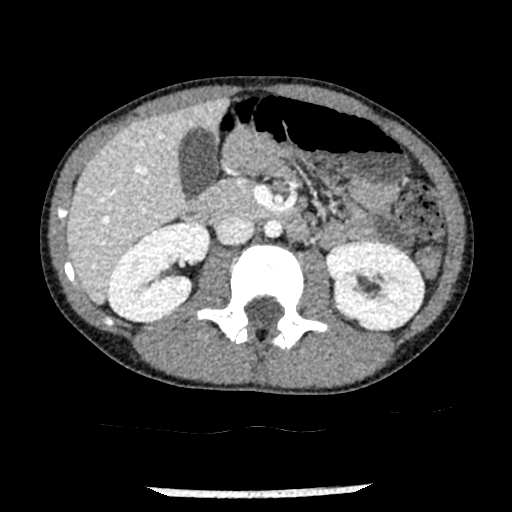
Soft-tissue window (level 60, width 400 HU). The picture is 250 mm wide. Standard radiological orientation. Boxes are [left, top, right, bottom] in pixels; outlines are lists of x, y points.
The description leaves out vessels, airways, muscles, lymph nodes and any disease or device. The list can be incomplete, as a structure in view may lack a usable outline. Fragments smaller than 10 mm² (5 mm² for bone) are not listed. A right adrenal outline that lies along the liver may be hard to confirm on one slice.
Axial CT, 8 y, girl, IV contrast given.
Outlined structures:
[{"structure": "spinal canal", "location": ["[244, 297, 284, 327]"]},
{"structure": "liver", "location": ["outline 223,98 228,99 228,104 217,125 218,139 209,127 195,125 182,135 177,144 183,211 144,233 120,254 109,272 104,302 100,305 95,303 78,278 67,235 68,214 84,170 101,148 127,126"], "area": "34.1 cm²"},
{"structure": "gallbladder", "location": ["[178, 127, 217, 201]"], "area": "5.6 cm²"},
{"structure": "pancreas", "location": ["outline 228,178 241,178 253,182 254,185 251,189 253,198 271,212 272,216 265,219 249,219 235,216 221,222 218,221 214,211 199,202 198,199 217,183"], "area": "4.8 cm²"},
{"structure": "duodenum", "location": ["[183, 204, 215, 224]", "[274, 209, 308, 241]"], "area": "2.9 cm²"},
{"structure": "small intestine", "location": ["outline 268,94 316,102 364,116 393,136 409,157 411,167 401,179 400,194 392,204 392,215 398,228 424,243 413,257 391,243 375,239 341,241 326,251 323,249 320,240 311,236 308,219 295,207 299,197 302,194 307,196 305,208 315,216 319,226 324,226 329,218 343,221 346,213 342,200 299,158 288,164 299,177 290,179 291,190 283,192 272,187 274,180 269,175 251,176 223,163 221,156 226,138 237,126 249,124 254,119 258,104"], "area": "40.0 cm²"},
{"structure": "large intestine", "location": ["outline 254,94 257,94 259,96 259,100 252,112 251,120 236,125 228,132 221,132 219,129 220,122 231,103 239,101", "outline 413,179 431,183 443,199 443,255 439,271 433,280 427,279 422,274 416,261 416,254 428,243 400,227 394,216 394,206 402,198 402,189"], "area": "9.9 cm²"},
{"structure": "right kidney", "location": ["outline 178,223 203,226 209,235 207,252 201,260 175,257 157,271 155,278 160,281 170,276 185,276 192,286 189,295 173,311 153,321 126,319 111,307 108,300 108,283 115,265 145,235"], "area": "15.3 cm²"},
{"structure": "left kidney", "location": ["outline 363,241 386,243 397,248 413,262 423,279 424,295 419,308 404,324 394,329 366,329 346,319 336,306 335,281 328,272 326,256 335,246"], "area": "16.5 cm²"},
{"structure": "bones", "location": ["[64, 262, 74, 281]", "outline 255,245 277,246 290,252 297,260 303,287 296,312 304,319 325,324 327,328 324,331 306,330 289,348 275,344 273,340 281,333 277,324 285,310 275,296 268,294 254,296 243,307 248,322 244,327 247,338 240,343 232,341 215,321 198,318 200,310 223,309 229,304 230,280 234,268 246,250"]},
{"structure": "skin surface", "location": ["outline 219,76 310,78 347,88 389,110 419,131 439,150 457,176 473,228 473,261 467,288 442,332 415,358 383,379 351,391 329,394 284,394 172,385 136,373 107,356 69,322 55,303 41,263 40,222 48,186 66,151 96,121 140,96 180,82"]}]